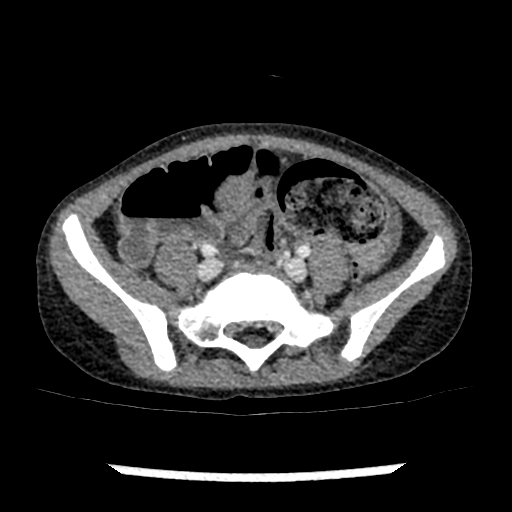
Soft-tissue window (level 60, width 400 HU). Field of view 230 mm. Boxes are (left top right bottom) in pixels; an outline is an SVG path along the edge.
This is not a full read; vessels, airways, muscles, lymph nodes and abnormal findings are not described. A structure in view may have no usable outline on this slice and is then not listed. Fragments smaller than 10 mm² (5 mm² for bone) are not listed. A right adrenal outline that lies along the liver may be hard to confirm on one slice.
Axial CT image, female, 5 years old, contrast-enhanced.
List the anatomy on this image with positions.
- Small intestine: outline M371 243L386 244L393 248L395 252L380 269L372 274H368L365 266L360 261L345 252V247L360 245L364 246Z
- Large intestine: outline M235 145L260 146L276 152L281 164L280 177L293 163L309 157L327 158L358 172L397 205L402 219L398 244L395 247L384 241L362 244L301 242L284 245L269 260L237 255L234 241L203 238L189 241L164 237L145 269H130L119 256L114 233L113 208L122 190L133 179L156 166Z with a hole M233 174H250L255 181L253 206L239 217L221 211L214 200L218 186Z; (348 256 364 284)
- Urinary bladder: outline M242 176H248L253 180L254 191L251 206L246 212L242 214L227 213L217 203L218 190L222 184L229 178Z
- Bones: outline M72 214L77 217L92 253L111 278L134 299L154 305L164 314L167 338L175 358V366L170 370H163L156 364L146 335L132 311L74 257L62 229L64 221Z; outline M244 272L274 277L308 313L329 318L333 324L331 331L304 347L282 343L255 370H251L230 349L197 344L178 325L181 310L200 304L228 278Z with a hole M242 320H274L284 328L264 347L251 349L222 333L227 323Z; outline M436 235L441 238L443 243V266L415 281L393 299L373 324L359 356L350 361L343 357L341 353L351 334V317L361 309L384 298L408 278L425 255Z
- Skin surface: outline M217 123H289L332 132L392 160L443 196L458 214L471 249V288L467 309L448 344L424 363L392 379L316 395L271 399L212 401L131 390L101 381L66 358L48 337L38 308L37 251L51 213L71 192L154 142L182 130Z